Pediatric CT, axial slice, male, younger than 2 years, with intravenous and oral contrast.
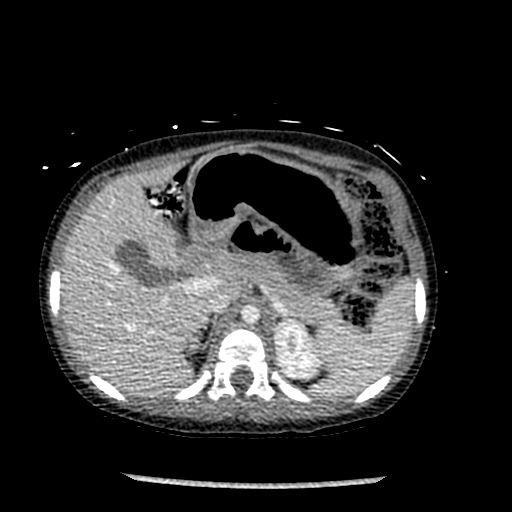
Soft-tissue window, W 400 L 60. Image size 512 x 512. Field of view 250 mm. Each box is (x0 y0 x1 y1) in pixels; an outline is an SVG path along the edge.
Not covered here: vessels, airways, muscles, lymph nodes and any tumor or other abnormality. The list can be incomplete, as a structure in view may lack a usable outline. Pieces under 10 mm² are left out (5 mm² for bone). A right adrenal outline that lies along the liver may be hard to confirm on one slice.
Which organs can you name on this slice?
Vertebral canal, liver, gallbladder, spleen, stomach, pancreas, duodenum, small bowel, large bowel, right adrenal, right kidney and left kidney.
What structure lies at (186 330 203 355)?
Right kidney.
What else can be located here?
- Vertebral canal: outline M238 364L248 365L253 371V382L250 387L245 390L235 389L229 381L230 370L235 365Z
- Liver: outline M188 158L191 159L166 178L143 182L137 189L143 208L179 238L177 268L154 261L146 244L133 236L116 240L111 249L113 260L142 290L161 291L181 285L188 294L195 295L228 284L237 290V296L221 310L209 315L186 342L182 354L193 369V380L169 395L137 397L120 391L89 370L74 353L61 311L62 255L79 218L104 186L127 174Z
- Gallbladder: outline M123 238H133L142 243L149 252L150 259L155 264L173 269L179 274L181 281L173 286L160 289H149L140 286L123 271L115 259L114 246Z
- Spleen: outline M404 275L412 281L414 305L409 340L399 359L349 399L327 402L310 396L308 385L326 373L313 330L321 324L341 322L368 334L377 306Z
- Stomach: outline M231 149L252 150L303 164L334 183L351 212L360 247L357 265L346 281L319 263L276 226L244 209L214 243L188 235L189 190L194 171L208 156Z
- Pancreas: outline M229 255L252 258L264 263L292 292L316 298L331 299L341 312V317L333 321L308 325L300 318L291 315L286 306L263 285L240 286L226 281L218 274V271L223 258Z
- Duodenum: outline M192 240L211 246L218 252L219 265L212 274L204 277L193 276L189 274L183 266L182 256L184 250L187 244Z
- Small bowel: outline M243 211L255 215L280 231L298 249L335 276L339 289L328 296L301 293L290 288L265 261L248 255L221 252L220 242Z
- Large bowel: outline M186 165L189 166V173L184 185V215L179 219L171 221L156 217L144 206L140 194V186L142 184L162 182Z; outline M335 172L362 176L379 186L404 249L401 273L376 304L368 331L343 321L344 314L337 303L358 268L362 243L350 205L332 176Z
- Right adrenal: outline M215 314L217 316L213 331L205 349L202 353H200V349L209 334L212 327V323L211 322L209 324L206 330L203 327L206 322Z
- Left kidney: outline M282 317L296 319L308 330L313 340L320 365V373L317 377L305 381L292 379L283 375L276 365L273 327L275 322Z
- Bone: (50 271 60 314); (90 375 124 399); (175 370 210 400); outline M238 329L255 334L262 342L264 353L262 360L267 367V384L274 392L268 400L256 393L250 395L246 393L253 383L254 376L250 367L241 363L235 366L229 375L230 384L235 392L233 395L224 393L217 399H213L208 394L214 385L216 364L221 361L218 356L221 343L228 334Z; outline M273 372H276L282 380L299 390L309 400L299 401L289 397L281 389L279 383L272 378Z; (356 376 389 402); (415 279 425 322)
- Body surface (skin): outline M236 127L292 128L351 140L386 160L413 193L435 256L437 306L423 361L407 390L385 412L362 421L306 433L169 432L117 417L92 405L72 386L58 365L42 322L39 270L46 233L67 192L93 164L132 144L179 132Z